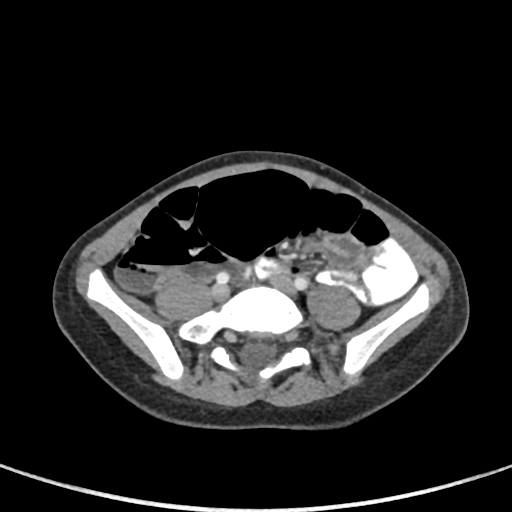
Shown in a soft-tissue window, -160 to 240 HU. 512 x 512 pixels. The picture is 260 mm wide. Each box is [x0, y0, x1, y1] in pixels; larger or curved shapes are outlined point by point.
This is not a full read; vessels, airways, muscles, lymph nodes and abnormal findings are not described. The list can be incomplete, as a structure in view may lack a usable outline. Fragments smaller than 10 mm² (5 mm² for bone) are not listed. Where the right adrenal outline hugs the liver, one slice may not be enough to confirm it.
Transverse CT slice, girl aged 6, with contrast.
Structures:
| Structure | Location |
|---|---|
| Large intestine | outline 265,167 286,170 316,186 314,210 336,193 343,192 362,201 361,214 347,231 336,233 320,229 283,241 277,247 277,256 302,267 305,271 299,275 292,275 278,263 260,257 251,261 238,260 243,274 236,282 223,269 208,283 176,282 143,295 125,291 117,284 113,275 117,261 137,233 144,214 163,195 190,184 197,184 201,189 205,182 219,176; 47.2 cm² |
| Small intestine | outline 260,259 264,259 278,265 283,271 281,273 270,275 263,280 259,279 256,276 254,263; outline 366,208 374,210 382,218 418,274 406,293 381,306 364,305 346,287 315,280 317,272 329,270 332,264 321,252 303,251 304,240 308,237 320,241 326,234 349,232; [315, 187, 334, 207]; 18.1 cm² |
| Bones | outline 95,271 100,272 113,292 127,306 163,329 182,366 181,374 177,378 171,378 164,373 143,340 121,317 105,305 89,297 90,276; outline 258,287 277,290 291,300 301,316 299,322 279,333 222,327 203,343 186,339 180,334 183,325 190,320 207,312 217,312 241,292; [213, 348, 231, 367]; outline 296,348 302,348 307,352 308,361 306,363 301,363 298,365 293,365 280,369 268,377 264,377 261,375 261,372 263,370 267,368 274,368 285,355; outline 421,286 425,286 427,289 428,299 425,309 407,319 389,333 373,350 359,369 352,373 346,371 344,365 348,343 354,337 371,329 394,314 |
| Skin surface | outline 237,151 296,154 339,170 436,235 450,249 461,268 469,312 460,342 414,388 362,423 332,431 212,430 168,423 142,412 117,394 85,362 58,326 53,309 54,280 62,258 85,231 181,170 213,156 |